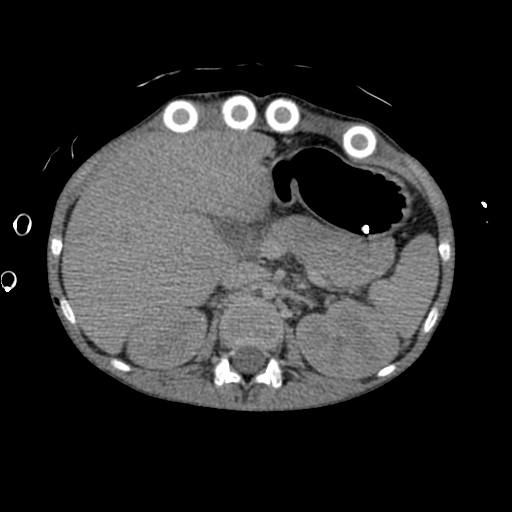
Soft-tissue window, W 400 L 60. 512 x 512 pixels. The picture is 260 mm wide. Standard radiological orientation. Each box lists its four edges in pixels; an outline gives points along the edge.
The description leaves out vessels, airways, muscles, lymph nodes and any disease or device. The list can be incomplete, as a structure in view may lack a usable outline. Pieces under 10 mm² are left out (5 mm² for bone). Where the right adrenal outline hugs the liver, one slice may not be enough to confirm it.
Axial CT, male aged 6, contrast-enhanced.
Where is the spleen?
Outline (420, 235) (432, 236) (435, 241) (437, 284) (419, 323) (406, 338) (370, 301) (367, 294) (374, 282) (393, 275) (406, 245).
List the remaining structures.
Spinal canal: left=232, top=346, right=265, bottom=373
Liver: outline (204, 130) (256, 132) (274, 141) (261, 160) (270, 183) (269, 203) (263, 215) (253, 221) (209, 214) (213, 232) (234, 252) (236, 261) (223, 270) (201, 304) (171, 309) (133, 326) (126, 333) (120, 350) (110, 353) (88, 335) (66, 291) (63, 257) (72, 214) (99, 170) (131, 139) (150, 133) (189, 135)
Gallbladder: left=214, top=218, right=252, bottom=251
Stomach: outline (312, 144) (329, 148) (355, 164) (386, 170) (400, 179) (413, 197) (405, 222) (387, 235) (364, 238) (326, 223) (296, 198) (289, 203) (281, 203) (272, 188) (272, 162) (300, 146)
Pancreas: outline (291, 215) (311, 216) (325, 227) (357, 240) (370, 242) (392, 237) (393, 260) (383, 273) (367, 283) (356, 286) (331, 285) (316, 270) (292, 255) (280, 241) (270, 240) (264, 251) (264, 239) (269, 230) (278, 220)
Right kidney: outline (183, 310) (200, 311) (206, 317) (204, 338) (191, 358) (173, 367) (152, 369) (139, 365) (128, 357) (126, 352) (128, 338) (136, 328) (166, 314)
Left kidney: outline (340, 300) (360, 302) (378, 311) (390, 324) (399, 341) (393, 359) (365, 377) (340, 378) (320, 372) (304, 355) (296, 339) (296, 326) (302, 318) (309, 314) (325, 314) (332, 303)
Bones: left=52, top=239, right=61, bottom=254; left=62, top=301, right=74, bottom=322; left=113, top=360, right=128, bottom=370; outline (223, 359) (227, 361) (227, 368) (232, 373) (236, 373) (242, 378) (241, 383) (237, 383) (235, 381) (224, 381) (220, 385) (216, 383) (215, 376) (213, 374) (213, 369); outline (271, 360) (274, 360) (277, 365) (281, 368) (281, 375) (284, 378) (276, 387) (270, 381) (269, 383) (265, 383) (257, 380) (258, 376) (266, 369); left=379, top=366, right=393, bottom=375; left=424, top=310, right=436, bottom=331; left=439, top=244, right=449, bottom=258
Skin surface: outline (217, 90) (290, 94) (366, 120) (418, 160) (439, 186) (451, 216) (455, 245) (449, 300) (420, 355) (380, 387) (339, 403) (288, 411) (239, 411) (178, 403) (141, 393) (106, 374) (78, 350) (64, 329) (52, 302) (47, 279) (49, 227) (64, 185) (93, 152) (168, 100) (183, 94)